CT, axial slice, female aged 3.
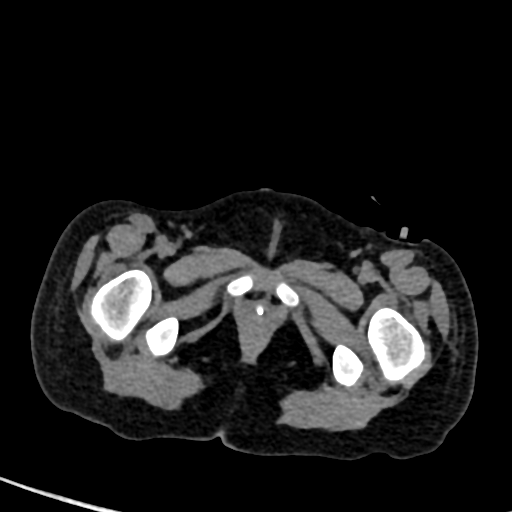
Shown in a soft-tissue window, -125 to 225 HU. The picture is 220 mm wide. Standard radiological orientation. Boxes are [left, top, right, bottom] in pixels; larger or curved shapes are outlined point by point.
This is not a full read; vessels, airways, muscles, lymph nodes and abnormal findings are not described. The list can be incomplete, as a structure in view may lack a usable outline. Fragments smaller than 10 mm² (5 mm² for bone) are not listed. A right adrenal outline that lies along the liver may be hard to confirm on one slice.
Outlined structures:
- Rectum: [242, 322, 265, 348]
- Right proximal femur: outline 132,269 142,270 149,277 152,287 151,301 133,330 123,339 115,340 107,336 93,319 91,304 94,295 102,286
- Left proximal femur: outline 384,307 394,309 408,321 419,333 424,343 424,357 420,365 398,380 389,380 384,377 367,339 371,317
- Other bones: [146, 317, 177, 355]; [228, 276, 252, 295]; [277, 284, 297, 304]; [333, 345, 362, 385]
- Skin surface: outline 251,189 273,189 304,196 360,224 433,243 456,263 475,311 477,367 471,398 463,415 436,448 412,458 373,456 331,460 253,455 211,441 132,440 61,409 46,396 32,362 31,318 48,260 68,224 86,208 108,200 181,209